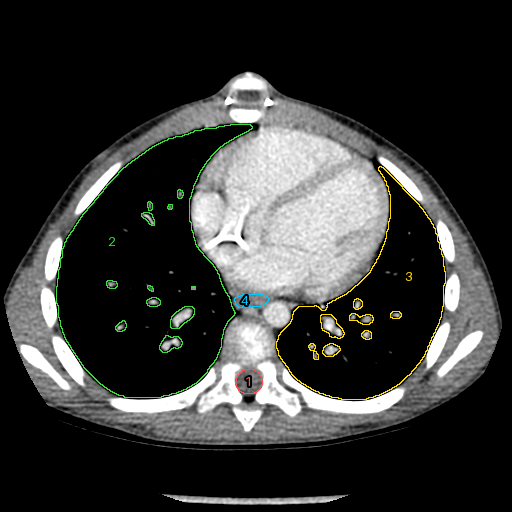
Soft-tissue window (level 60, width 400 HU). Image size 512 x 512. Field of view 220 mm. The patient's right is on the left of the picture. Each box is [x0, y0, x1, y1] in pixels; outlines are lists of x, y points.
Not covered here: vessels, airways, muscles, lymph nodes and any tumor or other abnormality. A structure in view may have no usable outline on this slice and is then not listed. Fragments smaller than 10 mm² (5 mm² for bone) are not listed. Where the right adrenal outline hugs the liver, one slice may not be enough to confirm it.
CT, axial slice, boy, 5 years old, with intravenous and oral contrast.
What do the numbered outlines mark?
1: spinal canal
2: right lung
3: left lung
4: esophagus
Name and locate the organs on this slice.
Right lung at outline 230,124 250,124 252,128 225,143 210,157 200,171 189,199 189,220 195,243 217,270 235,312 223,330 217,357 196,383 176,393 161,397 118,395 100,384 83,367 62,332 56,286 64,242 106,185 146,150 168,138 with a hole 185,306 194,309 193,315 178,328 172,328 171,317 with a hole 166,335 177,336 181,345 163,352 159,346. Heart at outline 264,126 304,130 333,140 368,161 385,184 388,215 383,236 359,277 329,299 311,300 240,291 223,277 196,239 191,206 204,169 226,145. The esophagus is at [234, 294, 269, 307]. The spinal canal is at [235, 369, 262, 393]. Left lung: outline 379,166 419,204 435,228 445,271 443,306 427,350 409,375 379,395 366,399 341,399 319,393 297,380 278,355 276,341 298,306 316,305 324,310 327,303 356,285 376,261 390,217 390,195 with a hole 352,313 359,317 369,314 373,319 363,324 350,320 with a hole 322,314 330,314 336,320 344,333 341,337 332,337 322,329 with a hole 330,343 340,349 332,356 326,356 322,351. Skeleton at outline 23,344 35,348 59,375 67,382 69,388 64,389 47,373 31,364 24,357 21,351 20,347; [41, 288, 56, 326]; [45, 238, 61, 279]; outline 55,337 61,339 67,345 78,362 82,370 82,382 80,384 69,374 58,358 53,346 53,339; outline 115,164 119,164 119,167 115,173 89,204 81,211 76,212 77,205 86,192; outline 212,368 215,374 213,383 201,391 190,404 186,403 179,409 157,412 134,412 121,410 112,403 113,400 119,398 132,400 149,400 165,398 179,394 199,383; outline 229,363 236,364 239,366 239,369 235,372 234,376 234,384 241,395 239,402 233,404 229,401 221,401 208,409 200,411 199,402 202,396 208,393 217,385 221,379 222,367; [230, 109, 262, 122]; [234, 409, 260, 431]; [240, 327, 262, 357]; outline 264,362 269,362 273,364 276,370 275,378 278,383 284,389 297,396 300,409 293,416 286,413 277,404 271,402 260,403 256,399 256,394 263,385 263,373 257,366; outline 285,369 298,383 312,392 327,398 357,402 370,400 396,389 401,390 402,395 389,407 377,412 343,413 318,409 310,407 304,399 302,393 284,381 282,372; outline 381,158 386,159 392,163 408,177 419,190 422,198 417,199 412,195 381,163; [427, 323, 449, 367]; [437, 222, 454, 260]; outline 477,331 480,331 482,333 479,342 469,353 459,359 442,376 439,375 438,370 453,354 459,343 469,334; [445, 275, 459, 310]. The outer skin contour is at outline 242,74 259,76 293,97 344,114 374,130 412,157 433,177 462,219 488,269 500,318 497,338 483,370 467,388 450,400 403,423 335,440 285,445 192,445 145,439 83,421 55,408 39,391 18,350 4,309 3,295 47,216 76,175 116,140 151,118 202,98.